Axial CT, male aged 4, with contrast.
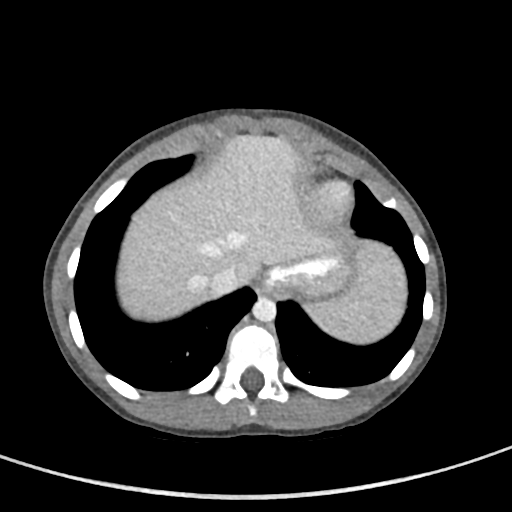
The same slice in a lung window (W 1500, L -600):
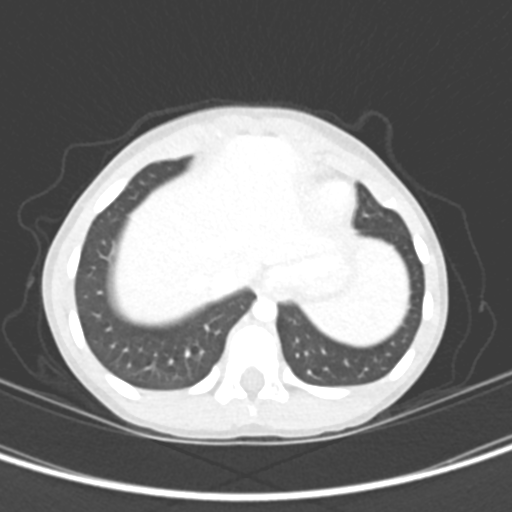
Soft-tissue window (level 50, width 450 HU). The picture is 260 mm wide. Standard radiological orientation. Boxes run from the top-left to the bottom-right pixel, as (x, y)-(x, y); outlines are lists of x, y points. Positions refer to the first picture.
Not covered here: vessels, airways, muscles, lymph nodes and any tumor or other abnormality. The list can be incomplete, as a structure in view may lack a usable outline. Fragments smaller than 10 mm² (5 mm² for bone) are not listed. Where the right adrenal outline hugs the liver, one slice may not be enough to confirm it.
Structures:
| Organ or tissue | Where |
|---|---|
| Spinal canal | (240, 369)-(264, 393) |
| Right lung | outline (185, 156) (191, 158) (187, 169) (154, 189) (128, 216) (112, 250) (110, 291) (113, 304) (128, 320) (149, 326) (177, 321) (245, 288) (249, 292) (249, 308) (229, 330) (221, 356) (202, 379) (181, 389) (144, 389) (109, 371) (91, 351) (78, 316) (74, 282) (82, 246) (92, 221) (145, 166) |
| Left lung | outline (359, 182) (379, 204) (401, 217) (411, 235) (413, 249) (423, 267) (421, 320) (406, 351) (382, 377) (358, 385) (314, 385) (297, 377) (282, 354) (276, 329) (279, 304) (296, 304) (320, 332) (333, 340) (357, 347) (372, 346) (393, 334) (410, 307) (410, 280) (400, 254) (390, 243) (361, 235) (354, 228) (352, 221) (358, 205) (356, 184) |
| Heart | (302, 178)-(354, 230) |
| Esophagus | (261, 265)-(283, 291) |
| Liver | outline (246, 134) (284, 138) (295, 145) (304, 167) (300, 192) (303, 210) (320, 228) (351, 236) (351, 246) (341, 253) (319, 253) (271, 263) (245, 283) (167, 317) (144, 319) (132, 314) (120, 298) (118, 278) (124, 240) (135, 215) (159, 191) (200, 175) (227, 141) |
| Spleen | outline (361, 240) (389, 247) (403, 268) (407, 286) (405, 305) (396, 324) (378, 339) (366, 343) (346, 341) (330, 334) (302, 306) (331, 298) (355, 281) (357, 268) (354, 251) |
| Stomach | outline (318, 255) (337, 255) (349, 258) (355, 265) (356, 273) (353, 281) (338, 293) (316, 301) (307, 301) (286, 289) (281, 266) (288, 262) |
| Skeleton | (67, 247)-(79, 277); (69, 311)-(83, 347); outline (119, 180) (125, 181) (120, 191) (102, 209) (99, 211) (95, 211) (94, 206) (99, 197) (112, 184); outline (107, 375) (113, 376) (131, 386) (137, 392) (139, 397) (136, 399) (132, 399) (122, 395) (110, 385) (106, 379); (190, 367)-(219, 393); outline (252, 325) (264, 329) (274, 339) (278, 364) (277, 378) (287, 393) (287, 399) (282, 402) (259, 397) (258, 394) (265, 384) (264, 375) (252, 364) (244, 369) (239, 379) (239, 384) (246, 394) (245, 397) (233, 397) (223, 404) (216, 399) (215, 395) (225, 377) (226, 367) (230, 360) (232, 339) (240, 330); outline (286, 368) (297, 380) (305, 385) (323, 388) (344, 389) (348, 392) (340, 398) (322, 398) (311, 393) (301, 386) (284, 381) (283, 373); (384, 198)-(395, 207); (390, 350)-(414, 379); (414, 235)-(429, 263); (423, 293)-(433, 319) |
| Outer skin contour | outline (221, 108) (294, 111) (317, 118) (346, 133) (372, 152) (401, 183) (435, 237) (445, 276) (445, 316) (438, 341) (409, 386) (392, 402) (360, 423) (294, 437) (200, 438) (164, 433) (129, 421) (109, 408) (72, 370) (56, 341) (44, 302) (44, 270) (52, 244) (76, 203) (103, 170) (140, 137) (180, 118) |